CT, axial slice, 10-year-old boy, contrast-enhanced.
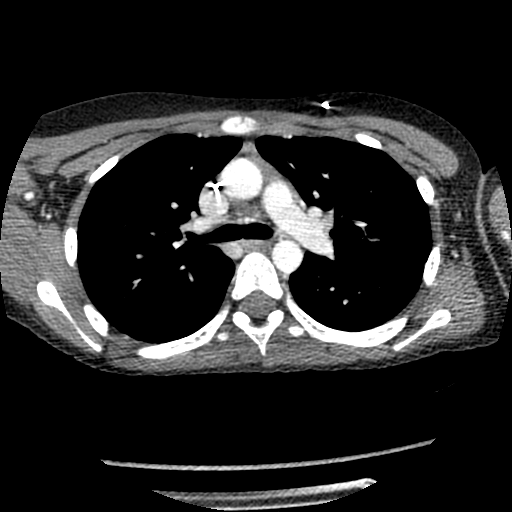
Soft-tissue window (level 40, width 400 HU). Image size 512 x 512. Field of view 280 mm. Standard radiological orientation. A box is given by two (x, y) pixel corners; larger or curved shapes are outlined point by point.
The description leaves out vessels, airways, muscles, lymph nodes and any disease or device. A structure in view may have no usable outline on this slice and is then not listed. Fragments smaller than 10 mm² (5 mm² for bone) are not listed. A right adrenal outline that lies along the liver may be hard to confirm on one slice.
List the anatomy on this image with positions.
- Right lung: outline (168, 135) (192, 135) (200, 139) (232, 137) (240, 142) (237, 152) (199, 190) (197, 209) (191, 210) (177, 225) (180, 237) (171, 243) (172, 247) (177, 249) (188, 243) (189, 235) (202, 238) (225, 225) (259, 226) (251, 237) (209, 243) (233, 264) (233, 273) (213, 316) (187, 335) (154, 342) (135, 338) (117, 328) (90, 298) (79, 268) (78, 226) (96, 183) (133, 151); about 71.6 cm² on this slice
- Spinal canal: (242, 291)-(273, 317)
- Esophagus: (243, 240)-(264, 250)
- Left lung: outline (266, 136) (282, 139) (328, 137) (371, 147) (390, 157) (415, 183) (427, 208) (431, 244) (416, 291) (393, 316) (363, 330) (340, 330) (316, 320) (298, 304) (290, 288) (290, 276) (302, 264) (306, 253) (332, 261) (335, 259) (336, 248) (330, 233) (335, 227) (336, 211) (331, 206) (324, 208) (317, 201) (307, 202) (291, 180) (262, 156) (258, 141); about 62.0 cm² on this slice
- Skeleton: outline (43, 281) (48, 281) (53, 285) (72, 321) (58, 308) (46, 304) (39, 297) (37, 292) (37, 286) (40, 282); (64, 228)-(76, 264); outline (79, 329) (88, 338) (98, 345) (100, 349) (96, 350) (87, 343) (79, 333); outline (86, 306) (90, 306) (105, 320) (105, 333) (98, 332) (91, 325) (85, 313); (90, 157)-(117, 181); outline (224, 310) (226, 311) (224, 319) (210, 339) (203, 344) (186, 351) (162, 358) (151, 358) (140, 353) (146, 348) (179, 340) (193, 334); (233, 252)-(281, 298); outline (275, 310) (281, 311) (283, 316) (280, 322) (269, 335) (264, 345) (265, 350) (262, 353) (258, 344) (235, 323) (233, 320) (233, 315) (238, 311) (244, 313) (249, 318) (248, 324) (253, 328) (260, 329) (268, 324) (268, 316); outline (290, 302) (316, 322) (328, 328) (348, 334) (366, 332) (399, 319) (404, 319) (405, 321) (397, 333) (385, 341) (372, 346) (352, 345) (336, 340) (324, 341) (310, 334) (302, 326) (291, 312) (288, 305); (290, 327)-(302, 336); (356, 134)-(379, 147); outline (438, 310) (447, 310) (450, 314) (450, 319) (446, 324) (430, 328) (399, 349) (394, 348) (395, 345) (406, 340) (419, 331) (431, 316); (417, 177)-(433, 202); (424, 248)-(439, 283)
- Outer skin contour: outline (143, 91) (232, 98) (283, 98) (362, 91) (412, 102) (448, 121) (462, 133) (481, 161) (497, 177) (510, 210) (510, 299) (495, 338) (474, 349) (440, 353) (377, 369) (137, 376) (90, 367) (37, 337) (11, 317) (1, 299) (1, 210) (22, 151) (38, 122) (53, 110) (101, 96)